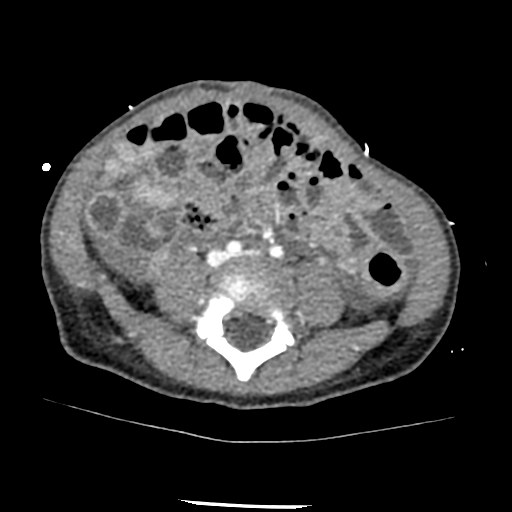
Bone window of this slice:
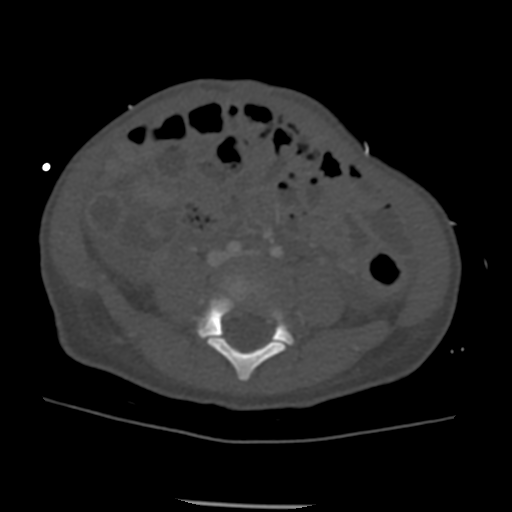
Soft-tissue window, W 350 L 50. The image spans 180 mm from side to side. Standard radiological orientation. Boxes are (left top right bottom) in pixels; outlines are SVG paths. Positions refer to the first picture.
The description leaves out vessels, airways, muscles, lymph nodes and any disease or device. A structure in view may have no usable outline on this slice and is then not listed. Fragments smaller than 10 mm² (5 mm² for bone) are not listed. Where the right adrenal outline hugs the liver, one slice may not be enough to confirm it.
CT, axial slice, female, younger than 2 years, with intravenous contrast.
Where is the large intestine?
Outline M236 189L257 192L265 196L269 202L270 214L263 218L237 219L206 236L191 233L180 223V208L187 197L197 193L220 196Z; outline M228 133H239L247 137L251 141V145L246 158V169L243 172L233 176L225 175L214 162L211 154L214 142L219 137Z; outline M375 241H385L390 244L405 264L408 272V282L404 294L398 299L383 304H377L369 298L364 290L360 276L361 253L367 245Z; 8.3 cm².
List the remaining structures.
Small intestine: outline M215 99L264 100L302 118L330 148L365 170L389 195L415 237L419 250L417 257L407 261L388 240L374 239L359 252L357 272L349 273L327 259L310 239L281 235L272 204L265 193L236 187L220 193L194 191L181 200L178 222L188 239L153 279L134 281L112 269L98 253L83 211L104 155L117 137L135 122L185 104Z with a hole M232 130L247 134L253 144L248 170L240 176L226 178L212 163L209 146L217 135Z; 40.8 cm²
Bones: outline M216 297H230L232 303L230 310L221 319L222 337L232 347L241 352H249L269 342L278 323L272 315L275 310L281 313V320L287 326L293 338V343L291 345L287 344L283 351L263 361L246 380L239 379L231 363L210 346L206 342V338H201L196 331L197 319L204 315L208 309V304Z
Skin surface: outline M206 80L261 83L314 100L373 154L426 190L441 207L457 244V294L443 335L426 358L411 371L391 381L310 405L235 409L158 393L84 363L65 348L55 325L40 258L42 221L57 180L92 137L130 109L167 89Z